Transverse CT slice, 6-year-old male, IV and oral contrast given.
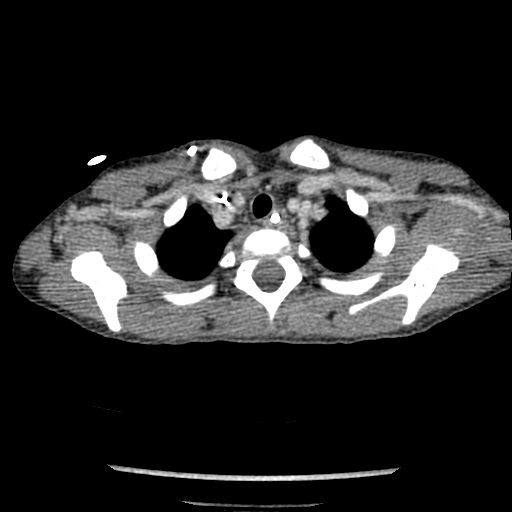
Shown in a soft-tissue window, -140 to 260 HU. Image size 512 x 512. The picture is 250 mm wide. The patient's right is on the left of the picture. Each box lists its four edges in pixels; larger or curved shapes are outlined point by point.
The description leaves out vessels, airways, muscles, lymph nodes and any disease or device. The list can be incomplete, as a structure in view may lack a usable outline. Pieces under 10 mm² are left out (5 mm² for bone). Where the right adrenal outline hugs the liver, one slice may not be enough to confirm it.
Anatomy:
| Label | Position |
|---|---|
| Right lung | outline (193, 206) (198, 206) (210, 218) (213, 225) (221, 232) (228, 232) (229, 237) (211, 269) (201, 277) (187, 279) (177, 277) (163, 267) (158, 258) (158, 247) (166, 232) (175, 226) |
| Spinal canal | left=253, top=259, right=284, bottom=291 |
| Esophagus | left=268, top=210, right=284, bottom=225 |
| Left lung | outline (333, 199) (342, 203) (358, 217) (371, 234) (371, 251) (368, 256) (360, 265) (346, 271) (338, 271) (325, 265) (315, 254) (310, 239) (314, 228) (330, 213) (328, 203) |
| Bones | outline (93, 251) (101, 254) (105, 264) (123, 280) (126, 286) (125, 295) (121, 297) (116, 304) (117, 318) (120, 324) (120, 328) (117, 331) (109, 327) (91, 288) (87, 284) (75, 279) (71, 274) (72, 261) (83, 252); left=135, top=243, right=156, bottom=274; left=164, top=198, right=186, bottom=225; outline (207, 286) (211, 286) (211, 292) (205, 297) (189, 304) (177, 304) (168, 297) (174, 294) (196, 292); left=202, top=148, right=236, bottom=179; left=221, top=252, right=235, bottom=266; outline (285, 255) (289, 255) (295, 262) (301, 279) (280, 302) (275, 313) (270, 318) (264, 305) (236, 286) (235, 280) (237, 277) (237, 270) (243, 261) (249, 259) (257, 260) (257, 263) (251, 273) (251, 278) (263, 292) (274, 292) (281, 285) (286, 275) (284, 268) (278, 261) (279, 258); left=244, top=228, right=288, bottom=254; left=290, top=139, right=328, bottom=168; left=298, top=244, right=309, bottom=257; outline (375, 275) (377, 276) (377, 280) (365, 291) (359, 294) (344, 294) (332, 291) (322, 283) (323, 279) (337, 281) (353, 281); left=346, top=190, right=368, bottom=215; outline (429, 244) (454, 253) (453, 255) (459, 261) (456, 269) (439, 278) (433, 291) (419, 307) (414, 319) (410, 323) (406, 324) (403, 322) (408, 297) (401, 293) (372, 301) (354, 313) (350, 313) (350, 307) (373, 300) (383, 292) (406, 280) (412, 268) (426, 252); left=375, top=226, right=394, bottom=255 |
| Skin surface | outline (300, 136) (319, 136) (367, 148) (421, 152) (448, 160) (464, 170) (510, 214) (510, 288) (420, 333) (405, 337) (333, 345) (228, 341) (146, 345) (89, 331) (33, 303) (17, 287) (14, 259) (28, 233) (111, 164) (206, 138) (268, 148) |